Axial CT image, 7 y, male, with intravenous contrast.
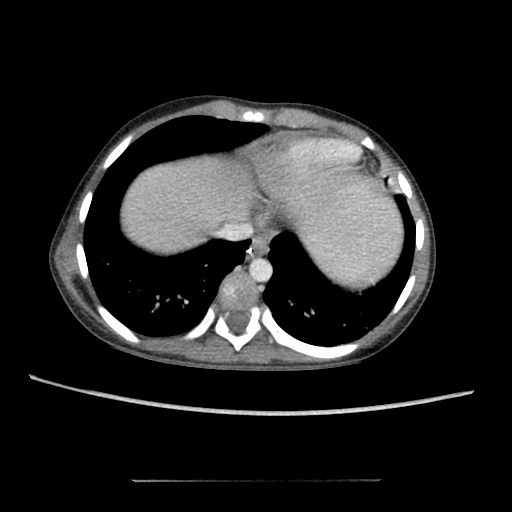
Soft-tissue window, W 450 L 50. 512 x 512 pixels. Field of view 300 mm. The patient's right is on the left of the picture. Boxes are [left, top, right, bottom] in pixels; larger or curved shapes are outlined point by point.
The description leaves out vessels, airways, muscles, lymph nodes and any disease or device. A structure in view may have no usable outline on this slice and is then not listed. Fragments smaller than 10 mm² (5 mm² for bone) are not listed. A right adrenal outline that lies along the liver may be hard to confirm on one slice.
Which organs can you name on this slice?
Spinal canal, right lung, left lung, heart, esophagus and liver.
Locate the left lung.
Outline 400,201 406,205 415,227 413,256 405,284 386,315 360,337 335,345 308,343 283,329 263,297 274,272 268,257 271,242 281,234 293,236 332,286 360,296 386,278 400,259 405,240.
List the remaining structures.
- Spinal canal: outline 232,309 242,309 248,313 248,324 245,328 240,331 235,331 231,329 227,324 228,312
- Right lung: outline 184,116 211,116 231,122 259,124 262,132 229,149 167,159 139,171 125,188 119,203 119,232 136,249 160,258 183,254 211,240 246,240 249,244 243,260 222,278 196,324 171,335 145,335 125,325 100,300 88,269 84,228 92,198 107,170 144,134
- Heart: outline 298,135 342,136 359,144 362,147 361,155 350,172 329,181 293,208 285,210 262,189 257,173 257,159 274,142
- Esophagus: [246, 242, 266, 259]
- Liver: outline 209,156 234,160 249,170 255,187 250,211 253,233 250,236 231,240 211,235 176,251 161,252 143,247 126,234 121,220 122,205 130,186 142,172 160,164; outline 351,176 379,181 392,200 402,224 401,246 391,268 375,282 359,287 331,278 310,253 293,222 294,213 312,196 326,186
- Bones: [76, 244, 87, 277]; [79, 193, 91, 221]; outline 100,308 106,310 116,320 127,328 137,339 137,341 130,341 113,329 102,317 99,311; outline 128,137 130,137 130,139 122,152 109,165 104,167 105,161 108,156; [187, 309, 213, 337]; outline 253,308 257,308 259,310 259,316 257,321 260,327 251,338 237,350 227,338 220,335 216,331 216,325 221,317 229,333 234,336 242,336 247,332 246,328 249,323 252,314 251,311; [243, 111, 263, 120]; outline 266,309 269,311 275,323 283,331 296,340 313,346 326,348 352,344 356,346 346,354 331,358 320,358 299,352 286,345 279,343 276,340 262,321 262,316; [362, 137, 373, 148]; outline 412,276 414,277 414,283 412,288 400,308 395,312 394,309 398,299 408,280; [398, 173, 411, 197]; [416, 220, 424, 249]
- Skin surface: outline 201,95 256,102 295,102 328,108 373,130 404,162 430,215 435,266 431,285 419,310 405,329 379,352 357,363 319,369 247,371 190,367 116,349 94,336 71,312 52,276 49,251 78,184 106,144 129,121 166,102